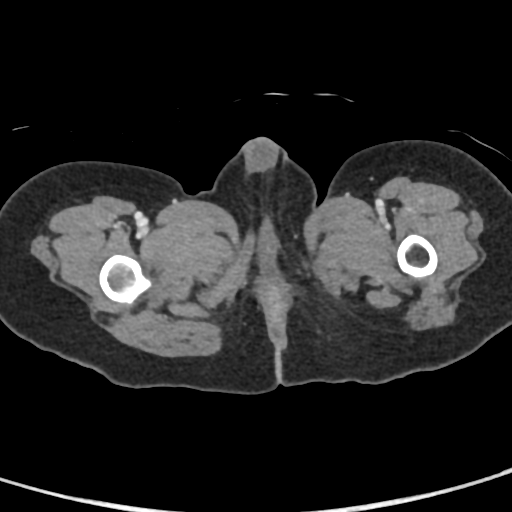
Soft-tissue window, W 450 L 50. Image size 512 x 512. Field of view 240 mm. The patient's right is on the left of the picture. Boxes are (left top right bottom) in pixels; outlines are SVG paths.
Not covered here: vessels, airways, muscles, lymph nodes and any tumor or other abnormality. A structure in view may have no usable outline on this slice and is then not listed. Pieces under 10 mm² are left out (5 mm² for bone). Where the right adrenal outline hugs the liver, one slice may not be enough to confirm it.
Axial CT, male, 2 years old, contrast given.
On this slice:
| Structure | Location |
|---|---|
| Gonad (testis) | outline M260 137L267 138L277 145V156L274 164L271 167L251 171L248 170L245 166L243 147L251 140Z; 2.1 cm² |
| Bones | outline M115 255H122L133 259L139 265L141 273L149 282L148 287L130 302L115 301L111 299L107 296L100 285V271L104 264Z; outline M411 235H417L424 238L435 251L437 257L436 265L434 270L427 275L416 277L405 272L400 267L398 262V249L403 240Z |
| Skin surface | outline M258 135L273 139L307 172L315 185L319 202L324 199L338 169L351 156L386 142H443L482 162L509 185L511 191L510 329L458 361L383 383H305L242 395L182 387L120 385L41 349L1 326V201L27 180L66 162L99 160L156 170L194 195L209 190L222 167L244 142Z |